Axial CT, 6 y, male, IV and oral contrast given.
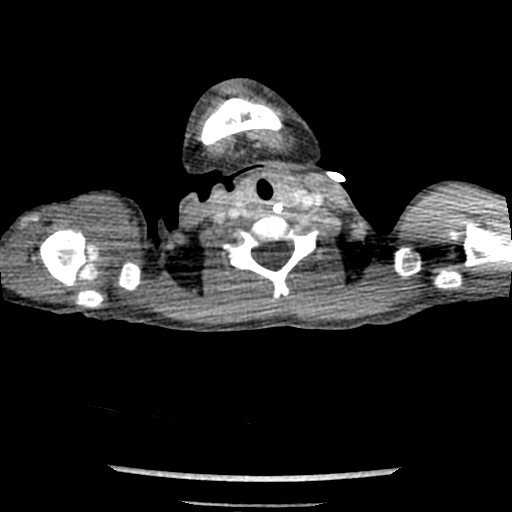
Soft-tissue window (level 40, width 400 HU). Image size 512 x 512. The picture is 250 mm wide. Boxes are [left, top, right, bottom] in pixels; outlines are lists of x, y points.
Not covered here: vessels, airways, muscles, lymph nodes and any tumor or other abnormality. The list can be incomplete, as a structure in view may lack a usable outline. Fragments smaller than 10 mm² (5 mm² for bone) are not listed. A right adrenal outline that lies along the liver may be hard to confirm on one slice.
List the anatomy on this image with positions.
| Organ or tissue | Where |
|---|---|
| Spinal canal | [251, 241, 294, 270] |
| Esophagus | [271, 201, 283, 213] |
| Skeleton | [40, 230, 96, 285]; [78, 291, 101, 306]; [120, 264, 138, 289]; outline 233,98 242,99 251,104 265,106 276,116 279,121 279,127 277,129 257,128 242,130 220,138 213,143 205,143 201,138 206,121 226,101; outline 291,231 300,236 316,231 317,233 314,240 315,246 311,251 300,258 287,272 284,278 284,283 288,292 286,295 280,293 277,297 274,296 275,286 271,279 250,269 240,268 233,265 230,262 233,257 230,255 231,252 223,245 228,244 232,248 240,246 244,242 242,232 245,232 256,243 250,248 250,256 252,259 263,268 277,272 289,261 294,252 294,240 289,237; [253, 216, 285, 237]; [396, 248, 421, 275]; [436, 271, 460, 287]; [464, 222, 511, 266] |
| Outer skin contour | outline 234,78 253,80 270,88 305,121 319,146 320,153 315,163 317,170 342,184 363,216 379,228 390,226 419,192 439,182 469,182 494,192 510,207 510,292 483,301 431,307 381,325 349,329 269,327 245,331 182,331 52,313 20,305 1,295 1,230 31,208 94,190 111,190 134,202 146,218 162,217 176,222 180,207 189,196 194,194 205,200 209,193 207,180 189,170 184,162 184,134 190,114 202,95 213,86 |